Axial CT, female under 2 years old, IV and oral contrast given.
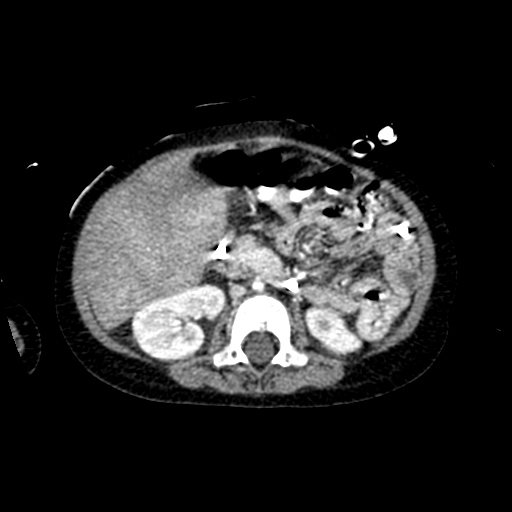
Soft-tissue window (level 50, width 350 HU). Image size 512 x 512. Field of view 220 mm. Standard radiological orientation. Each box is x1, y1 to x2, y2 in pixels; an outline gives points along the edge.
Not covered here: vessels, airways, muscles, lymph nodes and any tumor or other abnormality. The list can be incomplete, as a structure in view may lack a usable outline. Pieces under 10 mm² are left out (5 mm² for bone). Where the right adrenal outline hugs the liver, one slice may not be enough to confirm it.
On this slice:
The liver is at outline [194, 152, 196, 155, 191, 167, 219, 189, 227, 208, 226, 223, 208, 250, 203, 278, 144, 301, 132, 310, 126, 321, 111, 331, 104, 331, 92, 310, 84, 284, 84, 256, 96, 216, 118, 189, 152, 165]. The pancreas is at x1=240 y1=241 x2=283 y2=277. The duodenum is at outline [231, 226, 245, 230, 256, 237, 253, 242, 245, 246, 240, 252, 239, 261, 242, 264, 257, 274, 270, 279, 285, 275, 293, 276, 301, 287, 301, 293, 289, 294, 262, 281, 246, 279, 233, 280, 212, 271, 208, 263, 210, 252, 221, 235]. Small intestine at outline [320, 198, 347, 205, 353, 224, 360, 233, 372, 230, 376, 219, 390, 210, 398, 211, 412, 222, 420, 247, 421, 271, 419, 285, 411, 296, 399, 295, 389, 285, 382, 273, 383, 255, 370, 250, 339, 261, 330, 259, 325, 254, 330, 235, 318, 225, 309, 224, 296, 232, 289, 255, 279, 252, 250, 227, 260, 220, 282, 219, 269, 207, 300, 205]; outline [341, 270, 347, 271, 352, 276, 347, 287, 352, 297, 359, 305, 356, 313, 352, 317, 329, 306, 309, 302, 304, 298, 303, 295, 303, 286, 305, 283, 329, 282]. The large intestine is at outline [238, 146, 285, 147, 320, 162, 339, 164, 368, 180, 380, 181, 389, 192, 390, 205, 373, 220, 371, 228, 361, 231, 355, 224, 352, 205, 336, 197, 321, 195, 298, 203, 272, 205, 241, 189, 221, 187, 211, 173, 212, 159, 221, 150]; outline [365, 277, 376, 278, 397, 296, 411, 300, 408, 307, 395, 319, 385, 336, 374, 342, 365, 341, 358, 332, 356, 326, 361, 304, 355, 298, 350, 288, 353, 282]. Right kidney at outline [206, 283, 213, 284, 224, 292, 225, 305, 214, 320, 209, 321, 204, 317, 195, 320, 204, 333, 201, 346, 191, 355, 178, 360, 161, 360, 144, 353, 137, 346, 132, 334, 133, 313, 152, 300]. Left kidney at outline [313, 307, 322, 307, 337, 313, 344, 321, 345, 326, 358, 338, 361, 343, 354, 350, 348, 353, 340, 355, 333, 353, 309, 331, 306, 325, 305, 314, 308, 309]. Skeleton: outline [254, 296, 273, 298, 284, 307, 289, 323, 289, 344, 297, 353, 307, 358, 303, 364, 290, 363, 283, 366, 273, 363, 273, 358, 280, 350, 280, 340, 267, 329, 252, 329, 244, 336, 240, 347, 247, 358, 246, 363, 242, 361, 220, 365, 214, 363, 214, 356, 222, 353, 231, 342, 232, 326, 238, 308, 248, 298]. Outer skin contour: x1=11 y1=310 x2=40 y2=357; outline [261, 119, 287, 119, 314, 126, 378, 156, 410, 178, 429, 197, 451, 236, 457, 268, 447, 334, 439, 354, 421, 375, 398, 389, 363, 401, 323, 407, 245, 408, 163, 403, 129, 395, 100, 381, 71, 352, 58, 331, 54, 315, 56, 259, 76, 199, 107, 167, 162, 137, 201, 126].